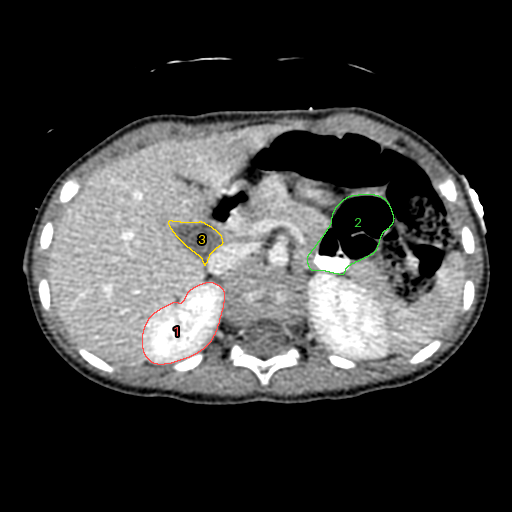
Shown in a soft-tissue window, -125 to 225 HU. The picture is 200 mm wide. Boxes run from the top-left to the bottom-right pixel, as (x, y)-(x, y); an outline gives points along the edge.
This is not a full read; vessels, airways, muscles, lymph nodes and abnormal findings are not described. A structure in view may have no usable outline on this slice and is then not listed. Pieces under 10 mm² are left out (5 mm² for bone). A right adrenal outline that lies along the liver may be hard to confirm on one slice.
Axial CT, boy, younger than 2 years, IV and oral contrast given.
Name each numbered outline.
1: right kidney
2: small intestine
3: gallbladder
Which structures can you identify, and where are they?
- Liver: outline (256, 125) (288, 126) (249, 157) (230, 182) (207, 203) (200, 219) (166, 220) (173, 235) (200, 260) (204, 276) (179, 298) (160, 305) (145, 318) (139, 337) (145, 361) (135, 367) (117, 365) (76, 345) (56, 313) (47, 262) (56, 228) (81, 187) (84, 175) (153, 142)
- Right kidney: outline (205, 282) (213, 282) (224, 291) (223, 308) (211, 341) (189, 357) (164, 364) (151, 362) (142, 348) (142, 333) (148, 318) (172, 302) (180, 303) (190, 289)
- Gallbladder: outline (169, 220) (181, 222) (204, 222) (215, 229) (221, 235) (223, 242) (209, 255) (207, 262) (204, 265) (202, 259) (175, 235) (168, 224)
- Duodenum: outline (236, 179) (245, 180) (252, 186) (264, 185) (269, 189) (270, 196) (268, 199) (249, 206) (239, 216) (234, 229) (231, 231) (216, 227) (205, 221) (203, 218) (210, 201) (220, 190) (230, 185)
- Pancreas: outline (272, 200) (294, 202) (311, 208) (323, 215) (328, 223) (317, 240) (310, 244) (302, 230) (296, 224) (281, 217) (269, 216) (261, 219) (252, 227) (256, 234) (265, 238) (264, 240) (238, 241) (235, 238) (235, 231) (241, 216) (253, 206); outline (366, 261) (374, 265) (389, 286) (395, 297) (395, 300) (393, 302) (389, 304) (383, 303) (369, 288) (352, 279) (347, 274) (348, 270) (354, 264)
- Large intestine: outline (294, 126) (308, 127) (317, 133) (360, 132) (402, 150) (427, 170) (448, 210) (456, 243) (445, 255) (435, 283) (426, 294) (413, 302) (404, 302) (370, 258) (378, 251) (384, 235) (396, 221) (390, 203) (382, 194) (331, 189) (271, 174) (253, 183) (238, 176) (260, 148) (283, 130)
- Spinal canal: outline (261, 315) (271, 315) (276, 317) (283, 323) (287, 331) (287, 340) (283, 346) (273, 355) (265, 358) (258, 357) (251, 353) (243, 341) (244, 327) (251, 320)
- Stomach: (286, 182)-(305, 201)
- Small intestine: outline (358, 194) (381, 196) (387, 201) (393, 214) (393, 222) (382, 233) (376, 250) (349, 265) (343, 274) (311, 270) (307, 256) (329, 226) (335, 207) (346, 197)
- Left kidney: outline (318, 272) (355, 282) (380, 301) (387, 330) (388, 354) (385, 357) (351, 359) (329, 351) (321, 343) (310, 318) (307, 285)
- Spleen: outline (452, 251) (459, 252) (466, 264) (461, 312) (455, 327) (408, 357) (392, 356) (386, 308) (396, 302) (411, 304) (427, 295) (436, 285) (438, 272)
- Bones: (39, 280)-(49, 308); (40, 223)-(53, 248); (60, 181)-(78, 202); (80, 349)-(112, 371); (175, 354)-(201, 371); outline (234, 346) (239, 347) (244, 354) (253, 356) (264, 362) (275, 356) (286, 354) (292, 349) (295, 350) (298, 355) (295, 359) (296, 362) (293, 365) (278, 368) (270, 375) (267, 382) (263, 383) (258, 375) (252, 369) (242, 365) (234, 364) (234, 360) (231, 356) (232, 349); (330, 355)-(353, 368); (411, 341)-(439, 363); (439, 180)-(456, 201); (461, 227)-(474, 253); (463, 281)-(474, 309)
- Skin surface: outline (332, 107) (376, 112) (417, 133) (461, 174) (479, 201) (489, 257) (487, 294) (473, 329) (444, 363) (411, 383) (350, 398) (303, 403) (209, 405) (109, 389) (83, 376) (57, 353) (34, 314) (24, 276) (23, 256) (38, 208) (67, 167) (119, 128) (152, 115)